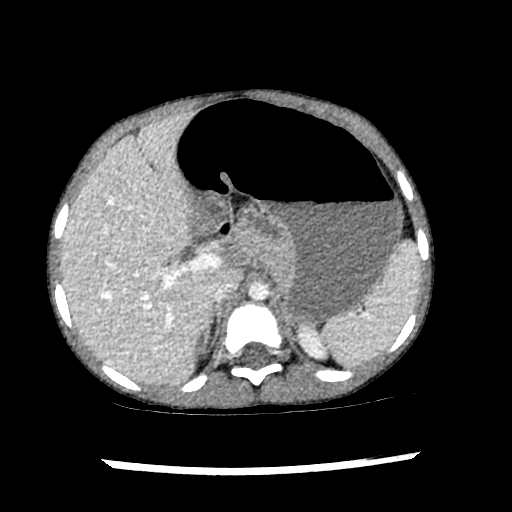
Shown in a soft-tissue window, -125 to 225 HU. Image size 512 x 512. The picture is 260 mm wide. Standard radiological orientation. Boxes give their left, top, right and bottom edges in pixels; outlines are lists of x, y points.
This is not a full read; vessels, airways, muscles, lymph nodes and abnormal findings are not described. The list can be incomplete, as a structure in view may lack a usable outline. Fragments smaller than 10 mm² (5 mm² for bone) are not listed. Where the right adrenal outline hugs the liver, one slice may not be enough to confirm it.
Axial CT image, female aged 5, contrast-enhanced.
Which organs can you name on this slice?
Vertebral canal, liver, spleen, stomach, pancreas, duodenum, small bowel, right adrenal, left adrenal, right kidney and left kidney.
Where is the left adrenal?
At left=280, top=307, right=296, bottom=340.
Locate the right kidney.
At left=197, top=329, right=210, bottom=357.
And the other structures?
- Vertebral canal: outline (255, 342) (261, 343) (266, 348) (268, 353) (267, 362) (262, 367) (257, 369) (249, 367) (242, 361) (242, 353) (244, 349) (249, 344)
- Liver: outline (188, 110) (193, 114) (179, 133) (174, 148) (175, 165) (185, 187) (187, 236) (183, 247) (166, 260) (165, 268) (171, 277) (190, 270) (218, 267) (240, 270) (243, 276) (237, 283) (223, 285) (214, 292) (212, 311) (193, 350) (191, 375) (175, 384) (150, 384) (133, 379) (102, 362) (82, 340) (62, 282) (62, 241) (74, 198) (100, 158) (128, 135)
- Spleen: outline (404, 240) (415, 241) (418, 252) (419, 285) (413, 308) (396, 336) (383, 350) (355, 366) (345, 367) (332, 355) (323, 337) (324, 328) (330, 321) (360, 306) (375, 292) (397, 247)
- Stomach: outline (237, 95) (280, 102) (344, 126) (361, 140) (396, 191) (403, 213) (401, 235) (377, 284) (354, 307) (319, 321) (304, 321) (290, 312) (287, 295) (293, 255) (288, 239) (281, 226) (240, 191) (231, 191) (226, 196) (228, 216) (213, 230) (208, 233) (190, 231) (188, 187) (176, 159) (178, 144) (199, 109)
- Pancreas: outline (242, 221) (246, 222) (256, 232) (280, 242) (287, 249) (290, 258) (290, 266) (285, 290) (281, 289) (276, 284) (273, 272) (269, 267) (246, 254) (238, 247) (234, 237) (234, 229) (237, 224)
- Duodenum: left=192, top=221, right=231, bottom=243
- Small bowel: outline (246, 205) (252, 205) (259, 208) (279, 228) (285, 238) (285, 241) (279, 240) (264, 233) (251, 225) (243, 218) (237, 218) (235, 216) (237, 211)
- Right adrenal: outline (218, 305) (222, 306) (219, 330) (216, 340) (208, 352) (208, 348) (214, 337) (216, 330)
- Left kidney: outline (304, 325) (314, 329) (320, 337) (328, 351) (328, 356) (326, 359) (320, 360) (311, 357) (303, 349) (298, 339) (297, 331) (300, 326)
- Bone: left=54, top=205, right=68, bottom=237; left=55, top=284, right=71, bottom=326; left=102, top=366, right=139, bottom=390; left=182, top=375, right=206, bottom=392; outline (242, 306) (264, 307) (270, 312) (275, 320) (277, 333) (280, 337) (280, 341) (276, 347) (269, 346) (260, 341) (249, 341) (233, 353) (226, 347) (225, 341) (228, 320) (232, 313); outline (274, 363) (279, 364) (281, 368) (277, 371) (273, 371) (266, 374) (258, 384) (251, 382) (246, 377) (236, 376) (231, 372) (233, 368) (244, 367) (252, 370) (258, 370); left=316, top=370, right=351, bottom=382; outline (411, 315) (415, 317) (412, 330) (403, 342) (394, 350) (391, 351) (390, 348) (399, 335) (404, 324); left=397, top=172, right=412, bottom=199; left=417, top=230, right=428, bottom=259
- Body surface (skin): outline (232, 91) (290, 92) (331, 102) (361, 115) (379, 130) (398, 154) (425, 207) (432, 235) (434, 267) (431, 300) (423, 325) (410, 347) (391, 367) (346, 397) (311, 405) (242, 409) (172, 409) (149, 405) (114, 391) (96, 378) (72, 352) (54, 317) (46, 279) (50, 223) (60, 195) (87, 149) (108, 127) (126, 116) (177, 98)